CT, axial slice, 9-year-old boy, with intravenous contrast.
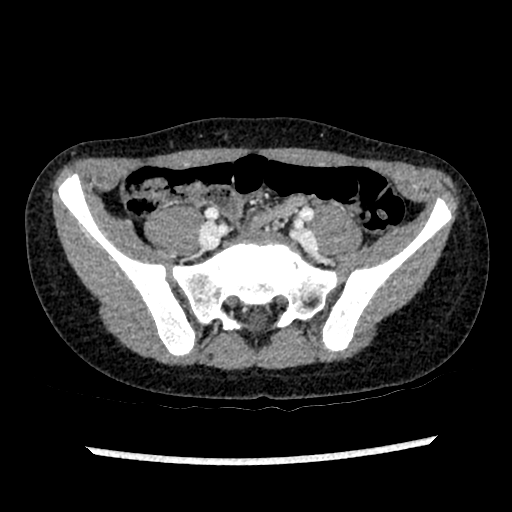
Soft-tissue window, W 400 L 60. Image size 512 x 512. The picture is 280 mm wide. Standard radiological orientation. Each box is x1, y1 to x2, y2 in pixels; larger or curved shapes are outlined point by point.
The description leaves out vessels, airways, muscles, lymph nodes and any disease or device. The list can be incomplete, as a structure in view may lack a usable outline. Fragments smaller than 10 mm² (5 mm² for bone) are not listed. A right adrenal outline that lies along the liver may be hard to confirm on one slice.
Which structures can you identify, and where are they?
Small bowel at outline [250, 152, 291, 164, 359, 164, 370, 167, 353, 205, 303, 205, 287, 218, 273, 220, 255, 231, 240, 234, 217, 208, 200, 203, 198, 199, 209, 188, 231, 186, 235, 179, 236, 159]. Large bowel: outline [223, 161, 232, 162, 231, 184, 209, 187, 191, 202, 164, 205, 141, 220, 132, 219, 127, 214, 120, 195, 120, 182, 130, 170, 148, 164, 183, 169]; x1=357 y1=169 x2=407 y2=233. Bone: outline [74, 174, 80, 181, 91, 216, 104, 237, 130, 259, 160, 264, 165, 268, 165, 280, 194, 333, 193, 346, 187, 353, 175, 355, 168, 350, 157, 332, 151, 312, 132, 281, 85, 230, 60, 198, 59, 187]; outline [240, 243, 258, 246, 282, 244, 310, 266, 334, 272, 336, 284, 325, 295, 323, 307, 308, 318, 297, 317, 280, 327, 277, 324, 289, 305, 284, 295, 275, 295, 265, 303, 246, 303, 232, 294, 221, 302, 219, 308, 239, 325, 238, 328, 224, 329, 218, 317, 207, 323, 200, 321, 172, 269, 203, 263]; outline [438, 198, 444, 201, 450, 211, 449, 220, 377, 288, 360, 314, 347, 346, 342, 350, 331, 350, 326, 347, 323, 341, 323, 327, 341, 296, 350, 274, 357, 269, 371, 268, 381, 264, 408, 246, 426, 224]. Body surface (skin): outline [216, 117, 312, 120, 427, 152, 444, 160, 464, 178, 483, 215, 489, 262, 485, 291, 475, 321, 448, 360, 415, 381, 376, 391, 319, 399, 225, 401, 169, 396, 126, 385, 90, 366, 64, 342, 36, 295, 26, 255, 26, 204, 41, 171, 54, 157, 76, 144, 137, 136].